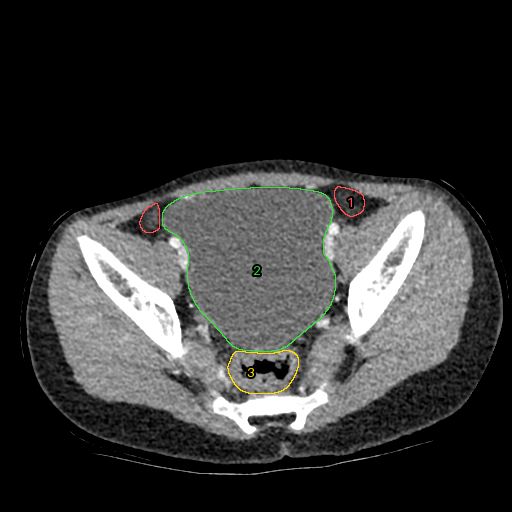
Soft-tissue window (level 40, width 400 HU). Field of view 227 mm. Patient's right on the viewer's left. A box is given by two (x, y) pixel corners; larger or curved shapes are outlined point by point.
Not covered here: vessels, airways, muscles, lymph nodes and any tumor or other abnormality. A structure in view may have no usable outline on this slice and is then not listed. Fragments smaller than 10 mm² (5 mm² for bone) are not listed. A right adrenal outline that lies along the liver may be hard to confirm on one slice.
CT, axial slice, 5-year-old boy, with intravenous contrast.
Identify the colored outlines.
1: small bowel
2: bladder
3: rectum
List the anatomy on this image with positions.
Small bowel: (139, 203)-(159, 232); (334, 186)-(364, 216)
Bladder: outline (250, 187) (318, 191) (329, 198) (332, 207) (331, 221) (323, 239) (323, 252) (335, 274) (333, 299) (317, 321) (278, 350) (242, 350) (226, 340) (199, 310) (190, 294) (186, 247) (162, 225) (165, 207) (182, 196)
Rectum: outline (282, 350) (292, 351) (298, 357) (296, 373) (289, 385) (283, 390) (274, 393) (248, 393) (240, 390) (232, 381) (227, 366) (235, 351) (273, 353)
Bone: outline (84, 235) (103, 246) (140, 279) (169, 296) (179, 321) (181, 345) (186, 350) (180, 357) (173, 357) (157, 344) (99, 286) (77, 239); outline (321, 386) (321, 390) (327, 395) (327, 401) (316, 406) (307, 414) (303, 427) (300, 429) (294, 429) (291, 426) (296, 419) (296, 413) (290, 411) (250, 415) (247, 418) (247, 422) (255, 429) (251, 433) (247, 433) (233, 419) (215, 412) (213, 408) (213, 403) (218, 397) (222, 397) (231, 404) (239, 405) (251, 399) (263, 398) (265, 396) (293, 396) (304, 398) (312, 395); outline (418, 210) (424, 218) (423, 237) (409, 272) (376, 321) (364, 333) (351, 340) (346, 337) (354, 336) (347, 312) (351, 281) (381, 249) (398, 224) (408, 214)
Body surface (skin): outline (266, 159) (302, 160) (365, 174) (427, 180) (448, 190) (465, 206) (489, 245) (502, 296) (501, 322) (495, 343) (466, 399) (441, 421) (378, 447) (342, 456) (247, 466) (210, 465) (142, 453) (101, 440) (77, 427) (55, 407) (38, 382) (26, 337) (26, 307) (32, 277) (54, 230) (80, 210) (138, 194) (196, 170)